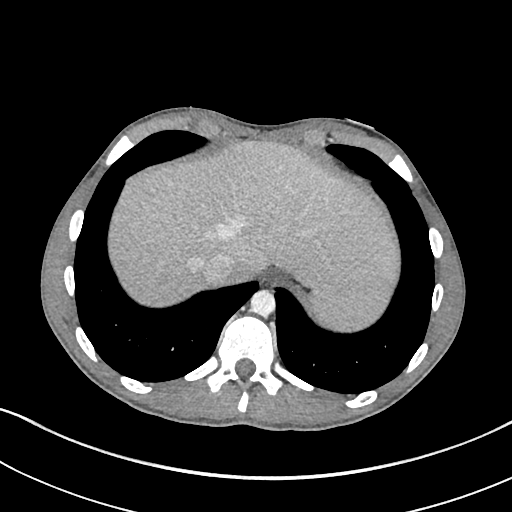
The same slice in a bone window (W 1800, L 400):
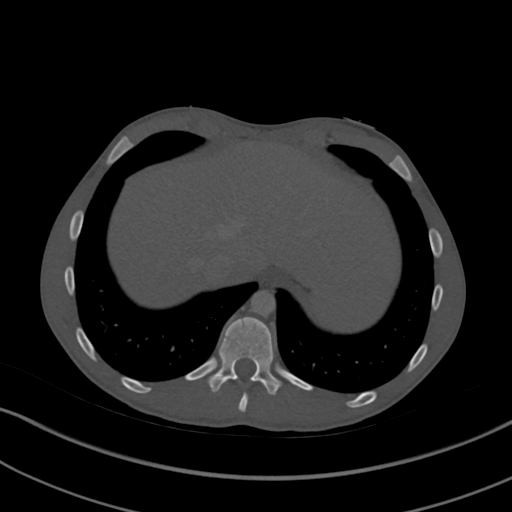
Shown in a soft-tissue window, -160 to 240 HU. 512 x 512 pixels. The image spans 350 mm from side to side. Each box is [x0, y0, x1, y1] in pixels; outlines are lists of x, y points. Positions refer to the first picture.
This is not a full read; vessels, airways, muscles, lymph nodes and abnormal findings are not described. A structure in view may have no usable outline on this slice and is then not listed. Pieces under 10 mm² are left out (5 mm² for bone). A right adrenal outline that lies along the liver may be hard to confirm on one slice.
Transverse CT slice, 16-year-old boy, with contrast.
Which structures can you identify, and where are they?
Right lung: outline 166,130 189,132 204,141 186,153 146,165 124,179 105,235 107,259 119,287 135,304 150,310 171,308 201,292 247,282 255,282 257,288 228,317 211,354 200,365 172,379 141,381 108,364 88,338 76,304 74,260 86,209 102,177 119,158 145,138
Liver: outline 246,140 273,141 295,147 363,188 382,209 391,230 396,256 394,282 374,269 359,265 310,289 281,267 270,264 259,272 242,270 232,273 221,284 199,289 169,305 150,306 133,298 114,269 108,246 110,223 125,185 138,174 157,166 206,158 229,144
Spinal canal: [235, 358, 255, 377]
Esophagus: [261, 268, 285, 287]
Left lung: outline 333,144 371,152 406,183 425,220 433,256 431,307 421,343 392,379 357,393 324,389 295,375 280,356 276,335 275,294 279,288 297,301 317,327 334,334 354,334 371,327 383,316 400,281 402,250 390,210 369,178 357,173 329,151
Spleen: outline 359,267 376,272 391,286 389,298 381,313 368,325 353,331 330,329 319,324 310,310 308,296
Bones: [64, 266, 74, 295]; [69, 210, 83, 240]; outline 77,328 80,328 82,330 93,347 94,355 96,358 95,361 82,349 78,343 76,338; outline 124,136 126,136 133,145 111,163 106,163 106,160 112,149; outline 122,377 136,380 144,386 149,387 151,389 145,393 138,393 132,391 121,382; outline 213,357 215,358 217,365 210,372 195,380 187,380 185,378 187,374 192,372; outline 246,316 261,321 271,334 273,358 269,365 269,371 281,383 274,394 268,393 260,381 250,379 256,370 256,365 248,357 241,357 236,361 234,365 236,379 228,379 214,392 208,383 209,377 222,365 219,349 224,337 223,332 229,323; [238, 392, 248, 411]; outline 276,364 300,380 312,386 312,389 304,390 291,383 276,371; [346, 391, 376, 407]; outline 397,155 403,160 407,166 411,174 410,181 405,179 389,165 389,163; outline 423,344 427,346 427,351 423,359 411,371 408,371 407,370 411,359; [429, 228, 442, 257]; [432, 284, 443, 310]
Skin surface: outline 182,107 203,108 252,124 285,124 308,118 354,120 386,136 407,156 451,233 463,271 465,299 459,327 447,350 431,370 396,402 359,421 320,431 276,431 250,425 192,425 163,419 124,403 93,382 66,352 48,323 40,291 42,261 54,223 76,187 124,128 154,112